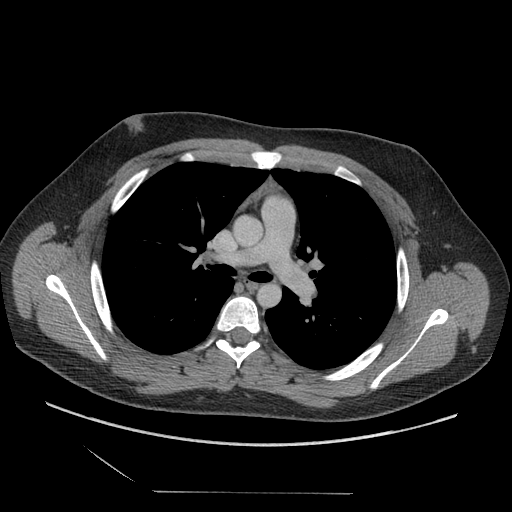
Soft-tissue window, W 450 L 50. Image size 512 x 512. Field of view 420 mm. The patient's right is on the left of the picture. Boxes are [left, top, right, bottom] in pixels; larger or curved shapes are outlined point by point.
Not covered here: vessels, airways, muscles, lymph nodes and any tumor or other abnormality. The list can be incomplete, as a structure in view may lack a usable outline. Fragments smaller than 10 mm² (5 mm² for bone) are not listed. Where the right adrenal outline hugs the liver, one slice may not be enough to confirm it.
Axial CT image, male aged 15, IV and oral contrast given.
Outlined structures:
Spinal canal: [230, 327, 248, 345]
Right lung: outline 179,162 254,168 267,171 267,176 235,208 231,218 205,242 201,250 195,245 177,243 183,250 196,254 191,263 192,270 199,266 209,270 215,264 230,266 235,272 230,276 233,287 209,332 198,343 174,353 156,353 137,345 118,326 106,294 102,254 108,229 118,211 147,180 with a hole 196,199 206,220 203,236 199,232; 132.4 cm²
Left lung: outline 277,168 329,174 358,186 373,201 391,235 395,255 395,302 391,314 381,332 358,355 334,367 315,369 301,365 274,340 266,322 266,312 281,301 284,288 290,290 302,306 310,308 319,293 311,273 317,273 327,265 318,256 317,248 308,259 297,255 302,239 300,214 294,198 274,178 272,171 with a hole 307,245 312,249 309,255 305,252; 114.4 cm²
Thymus: outline 270,176 274,177 287,192 285,193 276,188 267,189 245,201 245,199 265,179; 2.3 cm²
Esophagus: [244, 279, 258, 292]
Bones: outline 50,275 57,276 63,284 81,321 89,330 93,338 101,348 105,358 103,358 97,352 76,319 73,310 67,300 58,293 52,291 46,285 46,279; outline 94,264 96,265 101,278 101,283 109,311 110,330 102,321 94,302 91,284 91,270; outline 144,170 147,171 143,176 142,180 124,202 117,209 114,210 112,206 118,192 132,177; [181, 154, 192, 160]; outline 221,339 225,340 232,348 244,348 251,341 257,342 259,344 259,347 248,354 240,362 238,367 236,361 217,346 216,342; [218, 297, 259, 333]; [252, 152, 280, 167]; outline 378,344 381,345 381,349 372,361 363,369 341,379 327,378 327,376 341,370 353,362 363,353; outline 340,166 344,167 352,173 358,179 359,182 357,183 337,175 336,171; outline 437,309 445,310 448,314 447,319 441,324 434,324 427,328 415,343 415,345 399,363 389,370 381,378 375,387 371,387 374,380 388,366 398,360 410,349 420,335 431,314; [397, 248, 408, 308]
Skin surface: outline 150,112 202,112 263,126 348,130 403,144 417,151 491,243 509,278 510,290 503,318 485,364 455,387 408,409 368,421 332,424 279,418 191,415 129,407 69,383 24,353 14,338 1,290 1,236 20,211 102,134 130,116